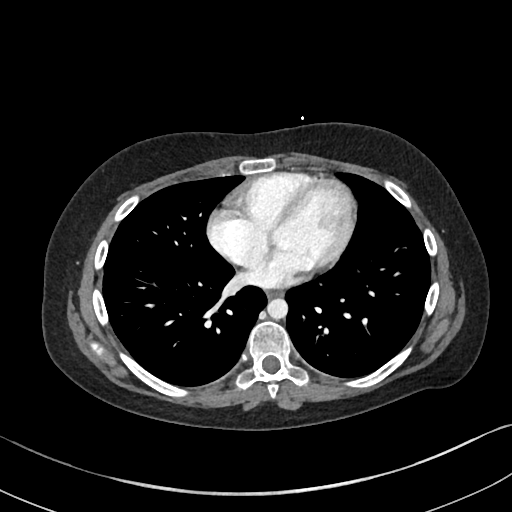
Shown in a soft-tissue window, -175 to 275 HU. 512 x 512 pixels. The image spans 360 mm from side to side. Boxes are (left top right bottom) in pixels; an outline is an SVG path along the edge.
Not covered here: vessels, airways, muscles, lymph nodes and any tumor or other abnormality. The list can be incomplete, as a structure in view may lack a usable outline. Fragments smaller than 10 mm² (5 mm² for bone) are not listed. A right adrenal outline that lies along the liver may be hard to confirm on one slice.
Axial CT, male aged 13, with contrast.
Outlined structures:
The spinal canal is at (262 356 279 373). Right lung at outline M229 175H240L243 179L211 213L206 227L212 247L235 270L223 289V295H232L242 287L252 285L263 290L267 303L238 361L227 373L200 386L174 385L142 367L114 335L101 291L104 262L118 224L142 199L180 181Z. Left lung at outline M345 174L360 176L391 195L413 219L429 258V286L415 330L405 344L376 369L351 377L327 373L309 363L296 348L286 326L290 309L286 293L316 282L332 271L345 257L354 235L360 202L341 178Z with a hole M368 289L376 293L374 298L367 293Z with a hole M315 305L322 309L320 314L314 311Z with a hole M344 311L352 315L350 320L341 314Z with a hole M363 317L368 319L369 335L360 322Z with a hole M320 324L327 326L330 332L316 341L315 336L321 332L317 329Z. The heart is at outline M264 173L338 180L347 185L356 203L355 223L340 256L319 275L296 285L266 288L254 282L231 265L207 235L208 220L217 206L246 178Z. Esophagus at (269 290 281 297). The skeleton is at (92 290 107 324); (92 344 101 353); (94 241 107 268); outline M135 196L137 197V202L133 208L121 219L116 220L115 215L121 205L130 198Z; outline M121 354L133 360L144 370L159 380L183 390L186 393L180 396H173L158 391L140 379L125 364L120 356Z; outline M264 322L277 324L285 332L289 342L287 359L292 366L302 368L306 371L307 381L304 384L298 385L290 379L284 378L268 381L257 380L244 389L237 385L236 377L244 370L251 368L254 364V359L250 352L252 331Z with a hole M269 354L274 355L280 361V368L274 374H269L262 369L261 362Z; (240 158 273 173); (268 384 277 397); outline M409 348L410 351L405 359L390 373L376 383L363 387L352 386L348 384L349 382L364 378L372 374L393 358Z; outline M387 182H390L397 186L407 196L410 203L409 206L400 202L387 189Z; (424 230 437 255); (425 283 439 313). The outer skin contour is at outline M320 122L361 124L399 136L435 165L455 194L481 249L489 284V311L483 343L474 363L459 380L445 387L418 391L342 419L286 429L242 431L182 425L126 411L87 392L58 368L48 353L42 330L46 252L65 207L99 166L137 142L166 134H252Z.